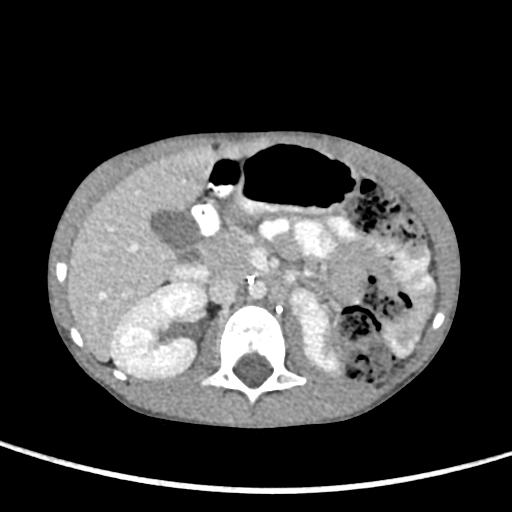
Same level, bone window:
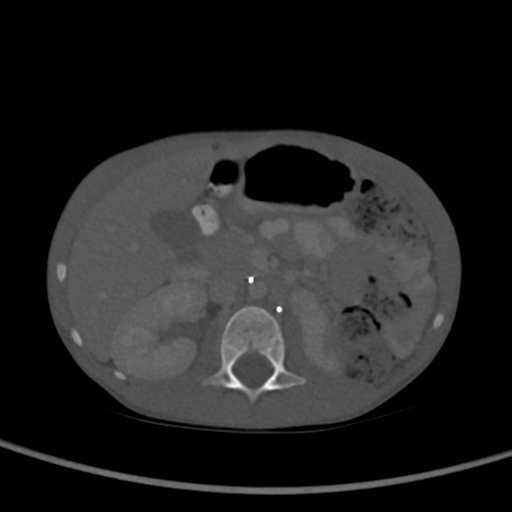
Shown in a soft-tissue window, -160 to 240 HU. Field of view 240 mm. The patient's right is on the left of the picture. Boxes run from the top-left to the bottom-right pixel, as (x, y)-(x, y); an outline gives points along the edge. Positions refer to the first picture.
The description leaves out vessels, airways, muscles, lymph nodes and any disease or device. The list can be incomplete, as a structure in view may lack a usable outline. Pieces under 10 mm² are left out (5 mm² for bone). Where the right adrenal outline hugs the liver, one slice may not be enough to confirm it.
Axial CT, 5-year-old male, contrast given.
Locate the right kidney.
Outline (181, 281) (198, 285) (208, 302) (204, 307) (167, 323) (161, 329) (158, 340) (165, 343) (178, 337) (192, 339) (197, 346) (192, 363) (181, 374) (168, 379) (143, 380) (123, 373) (114, 364) (109, 351) (121, 318) (134, 304) (152, 292); area 13.6 cm².
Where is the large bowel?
Outline (224, 157) (232, 157) (239, 161) (241, 164) (241, 177) (222, 209) (222, 220) (225, 228) (207, 239) (204, 237) (198, 222) (189, 208) (204, 184) (215, 160); outline (369, 273) (377, 276) (379, 286) (388, 294) (395, 296) (399, 289) (414, 302) (410, 309) (387, 323) (379, 333) (381, 340) (398, 361) (388, 377) (373, 387) (343, 376) (338, 339) (340, 310) (361, 300); outline (361, 170) (378, 178) (413, 211) (427, 232) (426, 244) (420, 247) (408, 247) (366, 235) (351, 223) (343, 208) (358, 189) (358, 173); area 24.5 cm².
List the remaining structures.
- Liver: outline (254, 139) (269, 139) (269, 142) (249, 153) (218, 156) (186, 208) (162, 207) (149, 212) (147, 226) (174, 254) (174, 262) (164, 281) (119, 318) (111, 336) (109, 357) (105, 362) (100, 361) (84, 343) (69, 299) (74, 240) (86, 214) (114, 184) (158, 158) (199, 145); area 34.2 cm²
- Gallbladder: (148, 209)-(203, 253); area 3.9 cm²
- Duodenum: outline (199, 246) (201, 246) (201, 254) (205, 264) (212, 271) (211, 277) (207, 284) (207, 288) (204, 290) (200, 285) (191, 280) (183, 279) (172, 282) (169, 281) (167, 278) (174, 266) (176, 255); area 2.5 cm²
- Pancreas: (203, 230)-(255, 283); area 4.2 cm²
- Stomach: outline (278, 141) (312, 146) (351, 164) (357, 175) (357, 187) (351, 198) (342, 207) (323, 214) (279, 212) (253, 215) (245, 210) (233, 213) (228, 202) (243, 177) (245, 158); area 16.3 cm²
- Vertebral canal: (233, 354)-(273, 386)
- Small bowel: outline (339, 211) (361, 234) (409, 249) (427, 246) (429, 274) (436, 288) (433, 307) (412, 350) (399, 358) (381, 333) (387, 325) (409, 312) (416, 302) (401, 288) (397, 288) (394, 294) (388, 292) (381, 286) (380, 277) (368, 272) (359, 301) (345, 303) (337, 313) (340, 376) (324, 371) (308, 360) (302, 350) (297, 317) (272, 297) (272, 278) (284, 275) (305, 286) (304, 268) (268, 246) (257, 231) (258, 223) (266, 215) (321, 216); area 33.1 cm²
- Bone: (56, 263)-(66, 281); (71, 328)-(82, 345); outline (246, 307) (262, 308) (275, 318) (284, 343) (283, 366) (288, 372) (305, 378) (303, 384) (262, 391) (251, 401) (240, 389) (203, 383) (221, 367) (220, 341) (230, 317) (239, 309) with a hole (251, 348) (264, 355) (274, 368) (273, 373) (254, 390) (245, 386) (231, 370) (236, 360); (433, 313)-(443, 328)
- Body surface (skin): outline (209, 131) (306, 132) (356, 142) (406, 165) (427, 184) (441, 203) (453, 227) (459, 250) (460, 279) (455, 312) (433, 358) (410, 382) (385, 401) (342, 421) (255, 432) (169, 421) (139, 413) (124, 405) (90, 377) (66, 347) (50, 309) (47, 266) (56, 226) (73, 192) (93, 169) (121, 152) (170, 136)